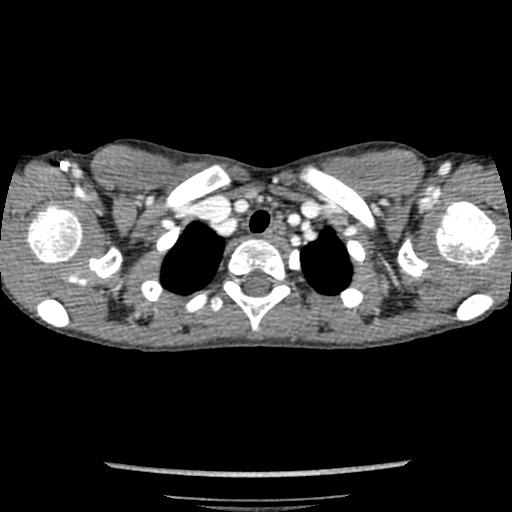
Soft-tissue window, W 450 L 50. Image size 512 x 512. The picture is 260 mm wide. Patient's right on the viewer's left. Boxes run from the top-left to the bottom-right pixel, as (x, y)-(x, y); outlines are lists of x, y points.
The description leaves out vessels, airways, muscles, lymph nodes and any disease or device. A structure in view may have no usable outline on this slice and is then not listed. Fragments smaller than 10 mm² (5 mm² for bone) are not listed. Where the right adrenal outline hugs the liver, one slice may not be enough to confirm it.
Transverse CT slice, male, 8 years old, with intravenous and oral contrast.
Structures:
Spinal canal: outline (253, 272) (259, 272) (267, 276) (270, 281) (270, 287) (268, 291) (261, 294) (251, 294) (246, 291) (244, 288) (244, 280) (247, 275)
Right lung: outline (193, 222) (199, 222) (223, 241) (221, 258) (213, 276) (201, 288) (190, 293) (177, 293) (162, 284) (162, 265) (168, 253)
Left lung: outline (327, 228) (333, 231) (342, 244) (351, 266) (349, 282) (336, 293) (323, 293) (313, 287) (304, 274) (300, 257) (304, 247) (317, 240) (322, 231)
Esophagus: (267, 224)-(283, 239)
Bones: outline (51, 208) (71, 212) (79, 223) (81, 238) (77, 248) (67, 259) (47, 262) (41, 260) (30, 246) (28, 233) (30, 225) (35, 220) (44, 216) (46, 214) (43, 213); outline (45, 300) (54, 300) (63, 307) (67, 314) (66, 324) (58, 326) (49, 323) (42, 318) (38, 312) (38, 306); outline (111, 249) (115, 249) (120, 254) (120, 264) (118, 268) (108, 277) (101, 277) (90, 268) (90, 259) (99, 259); (142, 280)-(161, 301); (156, 230)-(178, 250); outline (213, 166) (218, 166) (227, 175) (229, 181) (226, 184) (199, 197) (191, 199) (186, 203) (177, 203) (174, 205) (170, 204) (168, 199) (171, 193) (180, 184) (192, 176); (188, 295)-(205, 311); outline (228, 281) (236, 281) (240, 291) (245, 296) (252, 298) (266, 297) (271, 293) (275, 287) (280, 285) (286, 286) (289, 289) (289, 292) (286, 296) (274, 304) (261, 317) (255, 329) (252, 326) (248, 315) (224, 289) (224, 285); outline (248, 240) (260, 240) (267, 242) (277, 251) (283, 264) (284, 274) (282, 278) (278, 279) (260, 269) (250, 270) (242, 274) (237, 274) (230, 270) (229, 263) (232, 255) (243, 242); (288, 250)-(299, 269); outline (309, 168) (331, 176) (353, 190) (367, 206) (372, 218) (371, 225) (364, 223) (347, 210) (325, 197) (318, 189) (305, 179) (303, 176); (342, 288)-(362, 307); (347, 240)-(365, 261); outline (406, 241) (409, 242) (415, 255) (427, 265) (422, 270) (421, 274) (418, 276) (413, 276) (405, 271) (398, 261) (399, 251); outline (454, 202) (468, 202) (474, 205) (495, 226) (494, 235) (499, 242) (486, 261) (470, 265) (449, 260) (441, 253) (436, 241) (436, 234) (438, 229) (443, 227) (443, 217) (447, 213) (448, 207); outline (477, 294) (488, 296) (491, 299) (491, 304) (485, 310) (474, 317) (469, 319) (460, 319) (457, 315) (459, 307) (468, 298)
Skin surface: outline (122, 139) (145, 140) (258, 166) (283, 164) (369, 141) (397, 142) (429, 154) (464, 152) (484, 156) (497, 172) (510, 209) (510, 298) (496, 311) (471, 325) (404, 343) (365, 349) (231, 347) (151, 352) (99, 345) (52, 331) (27, 316) (1, 292) (1, 209) (12, 178) (19, 163) (28, 156) (53, 151) (87, 151)